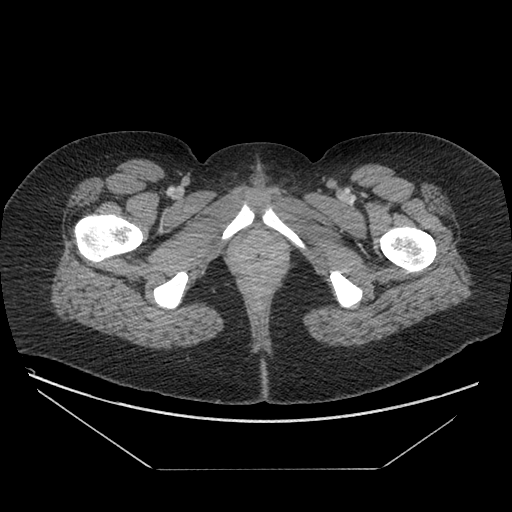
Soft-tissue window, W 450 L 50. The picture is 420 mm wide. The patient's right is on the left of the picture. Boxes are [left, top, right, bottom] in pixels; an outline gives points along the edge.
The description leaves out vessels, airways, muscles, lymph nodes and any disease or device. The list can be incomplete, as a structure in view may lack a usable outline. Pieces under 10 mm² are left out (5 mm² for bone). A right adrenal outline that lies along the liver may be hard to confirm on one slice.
Transverse CT slice, girl aged 13, IV and oral contrast given.
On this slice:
Right proximal femur at outline 99,215 112,215 132,224 141,232 141,242 133,249 107,255 100,260 86,257 78,248 75,228 77,223 82,219. Rectum: outline 247,277 262,277 267,278 271,281 271,293 267,303 267,307 264,311 256,311 249,305 245,290 245,279. The left proximal femur is at outline 397,228 417,229 425,232 433,239 435,254 433,260 428,265 418,270 411,270 398,265 386,256 381,248 382,236 388,231. Other bones at outline 182,271 187,274 188,278 178,304 174,308 161,306 156,302 153,296 153,291 157,287 169,281 178,272; outline 244,205 246,205 254,215 251,223 239,229 229,237 224,238 224,230 241,211; outline 269,209 271,209 276,216 297,235 303,245 302,246 299,246 287,236 264,222 263,216; outline 333,271 340,272 347,280 361,290 362,295 360,299 349,307 343,306 337,298 330,279 330,274. The skin surface is at outline 122,130 144,130 173,136 199,158 248,142 282,144 309,158 318,158 340,142 382,132 419,132 460,146 495,172 509,215 510,290 499,329 490,338 468,345 412,379 352,399 312,405 256,403 232,407 179,399 121,387 55,361 25,355 14,338 1,291 1,221 6,204 27,174 53,151 80,138.